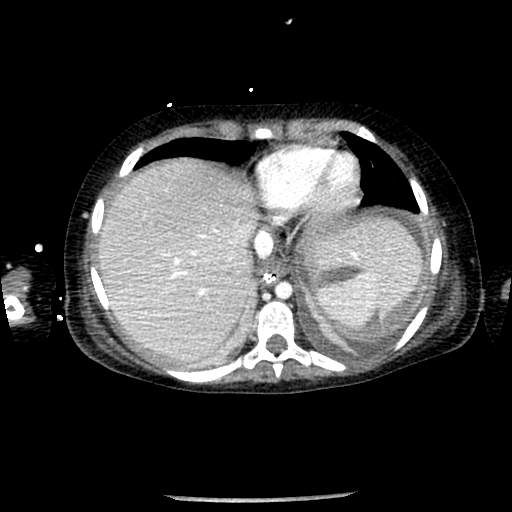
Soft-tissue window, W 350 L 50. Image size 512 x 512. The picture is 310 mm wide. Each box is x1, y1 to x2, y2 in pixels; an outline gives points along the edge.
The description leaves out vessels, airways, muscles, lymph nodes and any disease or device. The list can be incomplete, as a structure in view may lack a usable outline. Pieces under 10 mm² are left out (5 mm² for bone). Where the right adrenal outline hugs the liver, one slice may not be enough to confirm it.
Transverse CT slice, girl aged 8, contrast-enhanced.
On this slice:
Liver: outline [180, 158, 205, 162, 229, 172, 252, 188, 258, 204, 257, 223, 247, 249, 251, 282, 245, 303, 222, 344, 208, 356, 194, 362, 177, 361, 157, 353, 137, 342, 123, 329, 108, 302, 98, 258, 104, 221, 124, 184, 146, 168]; outline [373, 216, 385, 216, 402, 224, 414, 237, 423, 255, 421, 272, 413, 288, 381, 317, 382, 281, 378, 273, 362, 265, 349, 265, 312, 278, 307, 267, 307, 241, 310, 238, 329, 234]
Right lung: outline [181, 138, 210, 138, 227, 141, 239, 140, 249, 142, 253, 145, 254, 149, 246, 159, 239, 162, 208, 159, 192, 155, 176, 155, 172, 157, 161, 157, 140, 164, 143, 157, 155, 148]
Heart: outline [286, 143, 334, 146, 348, 150, 357, 158, 360, 195, 349, 214, 325, 223, 304, 215, 281, 225, 265, 221, 252, 169, 258, 157]
Esophagus: outline [268, 268, 277, 268, 284, 272, 285, 274, 270, 286, 260, 286, 258, 282, 259, 272, 262, 269]
Spinal canal: outline [274, 334, 278, 334, 285, 339, 286, 349, 282, 351, 271, 351, 266, 347, 268, 339]
Spleen: outline [362, 272, 371, 272, 376, 276, 379, 283, 379, 296, 370, 319, 359, 329, 351, 329, 332, 319, 322, 309, 316, 300, 316, 291, 325, 286, 349, 280]
Left lung: outline [345, 132, 371, 142, 389, 156, 399, 168, 411, 189, 417, 204, 416, 211, 382, 203, 368, 203, 364, 200, 360, 162, 347, 144, 342, 134]
Bones: outline [10, 295, 13, 295, 17, 298, 24, 310, 21, 317, 15, 320, 9, 318, 5, 307, 4, 301, 6, 297]; outline [100, 199, 103, 202, 104, 211, 100, 227, 96, 232, 94, 232, 91, 225, 91, 218, 94, 208]; outline [92, 268, 97, 272, 102, 283, 108, 303, 107, 308, 105, 308, 102, 305, 95, 291, 91, 277]; x1=120 y1=148 x2=142 y2=175; outline [271, 302, 280, 302, 291, 312, 293, 341, 299, 348, 307, 353, 317, 352, 342, 364, 344, 368, 342, 370, 329, 370, 313, 362, 306, 365, 295, 358, 288, 357, 276, 361, 261, 359, 251, 368, 247, 368, 242, 362, 228, 373, 203, 382, 183, 380, 169, 373, 169, 371, 195, 372, 215, 369, 234, 363, 238, 359, 242, 362, 244, 357, 258, 344, 257, 326, 259, 321, 257, 316] with a hole [273, 333, 281, 334, 288, 344, 288, 348, 277, 358, 265, 347, 266, 340]; x1=256 y1=128 x2=271 y2=137; x1=273 y1=363 x2=282 y2=376; x1=357 y1=127 x2=374 y2=140; outline [423, 308, 425, 308, 426, 310, 421, 323, 408, 340, 397, 348, 396, 347, 408, 326]; outline [412, 180, 420, 187, 425, 196, 427, 204, 426, 213, 422, 211, 418, 204, 412, 188]; outline [436, 239, 439, 241, 441, 247, 441, 261, 439, 269, 434, 273, 430, 268, 430, 259, 432, 247]
Skin surface: outline [288, 102, 349, 102, 374, 108, 406, 125, 438, 155, 465, 200, 482, 265, 487, 270, 510, 265, 510, 298, 495, 331, 477, 331, 447, 353, 369, 381, 279, 395, 198, 393, 123, 375, 90, 358, 60, 321, 38, 341, 22, 341, 14, 334, 1, 302, 1, 255, 34, 253, 53, 267, 61, 263, 66, 229, 78, 190, 95, 160, 120, 133, 146, 116, 175, 106]